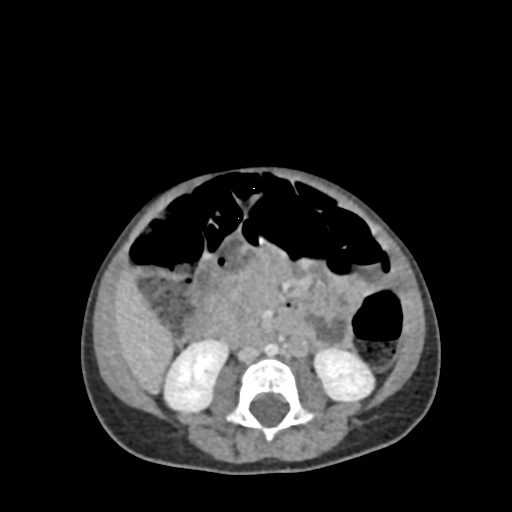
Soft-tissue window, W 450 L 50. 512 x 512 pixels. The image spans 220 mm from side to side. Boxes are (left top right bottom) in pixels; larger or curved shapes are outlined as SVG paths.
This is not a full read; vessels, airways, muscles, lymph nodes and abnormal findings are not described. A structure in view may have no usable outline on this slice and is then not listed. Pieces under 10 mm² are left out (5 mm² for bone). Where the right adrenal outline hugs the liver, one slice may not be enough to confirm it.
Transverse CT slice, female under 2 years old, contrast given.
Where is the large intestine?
Outline M185 193L193 194L205 208L208 223L205 251L195 281L189 333L184 344L177 349L174 338L134 280L126 263V252L148 221L171 200Z; outline M276 193L295 194L306 200L321 214L327 224L329 237L318 253L292 261L282 248L270 241L254 226L249 216L252 206L261 197Z; outline M380 289H390L399 295L404 313V327L395 361L387 370L375 372L351 345L350 318L355 306L365 296Z.
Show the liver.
Outline M123 270L173 343L172 354L156 395L137 382L120 347L115 323V294Z.
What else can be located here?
Right kidney: outline M202 339H213L223 343L228 349V355L215 379L209 405L195 412L178 411L170 407L164 399L166 375L176 357L189 344Z
Small intestine: outline M264 169L304 180L352 208L368 222L393 256L402 293L391 287H381L365 294L353 305L347 321L350 349L325 346L297 357L288 351L287 338L281 332L271 341L245 344L236 350L214 337L188 340L210 219L208 210L191 189L222 172Z with a hole M277 191H291L303 196L324 215L330 227V240L320 254L291 262L282 250L252 226L247 217L249 207L261 195Z
Left kidney: outline M326 348L347 350L368 368L374 377L375 384L367 396L359 400L349 401H338L331 398L313 363L317 352Z
Bones: outline M266 360H276L289 368L295 382L299 404L306 413L312 415L305 422L279 429L269 440L260 427L246 426L227 418L238 407L240 390L243 384L242 378L247 369L251 365Z with a hole M269 390L281 393L289 402L290 410L277 427L262 428L249 412L248 406L257 393Z
Skin surface: outline M252 166L286 168L322 178L365 204L398 237L421 272L437 320L441 363L435 394L419 422L394 443L317 469L230 475L148 461L121 447L108 434L88 397L82 375L80 340L90 289L108 253L149 202L194 178Z